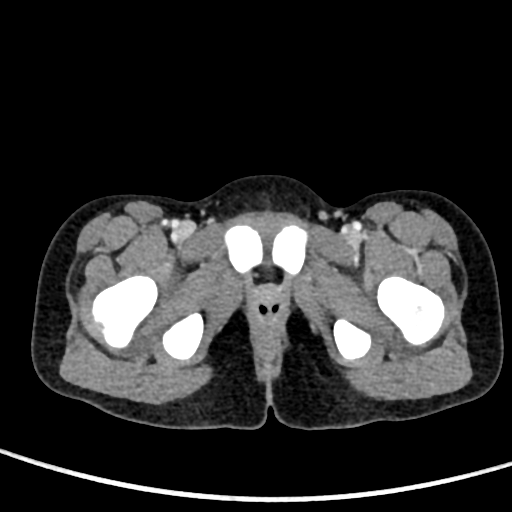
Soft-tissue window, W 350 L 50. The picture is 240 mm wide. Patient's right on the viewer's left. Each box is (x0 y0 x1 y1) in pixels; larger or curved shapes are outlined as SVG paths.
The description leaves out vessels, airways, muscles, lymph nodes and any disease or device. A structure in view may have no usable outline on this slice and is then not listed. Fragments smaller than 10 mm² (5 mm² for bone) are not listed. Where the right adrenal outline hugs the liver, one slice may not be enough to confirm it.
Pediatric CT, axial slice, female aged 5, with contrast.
Anatomy:
[{"structure": "right proximal femur", "location": ["outline M137 275H144L153 280L157 288V298L149 313L136 325L128 344L124 347H116L104 339L102 329L94 319L93 301L102 290Z"]},
{"structure": "left proximal femur", "location": ["outline M394 276L424 286L439 296L443 302L444 314L441 326L438 332L425 343L415 345L409 342L404 337L402 330L381 310L378 304L377 292L380 283L384 279Z"]},
{"structure": "other bones", "location": ["(163 313 203 359)", "(225 226 262 272)", "(272 225 306 274)", "(334 319 370 359)"]},
{"structure": "skin surface", "location": ["outline M262 174L293 178L335 203H348L379 192L406 189L438 194L461 208L481 232L497 277L503 357L490 388L468 403L418 419L352 429L305 431L276 422L248 430L154 427L108 415L64 397L45 385L34 367L31 354L36 289L46 251L60 226L72 213L92 200L119 194L198 198L236 179Z"]}]